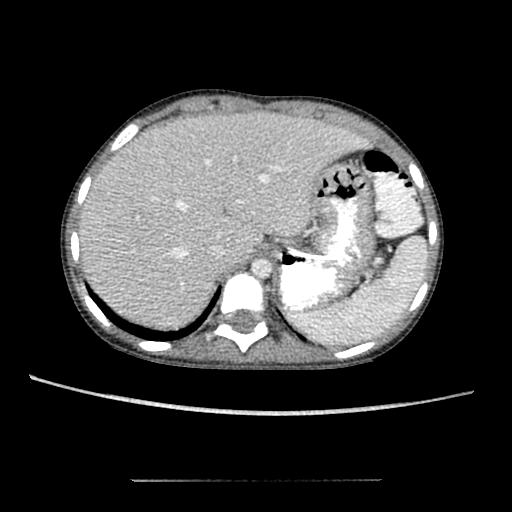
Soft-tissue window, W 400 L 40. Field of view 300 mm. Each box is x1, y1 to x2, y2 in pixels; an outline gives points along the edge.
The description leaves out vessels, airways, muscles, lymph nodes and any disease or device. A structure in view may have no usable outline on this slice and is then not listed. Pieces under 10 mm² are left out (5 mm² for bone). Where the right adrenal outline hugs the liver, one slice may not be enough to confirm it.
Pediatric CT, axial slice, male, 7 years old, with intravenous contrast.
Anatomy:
- Spinal canal: x1=232 y1=310 x2=255 y2=333
- Right lung: outline [95, 297, 98, 298, 116, 316, 122, 320, 130, 324, 134, 324, 136, 326, 140, 326, 142, 328, 158, 332, 177, 332, 193, 324, 204, 314, 204, 317, 202, 321, 193, 330, 180, 337, 165, 340, 146, 339, 135, 335, 117, 325, 102, 310, 95, 300]
- Liver: outline [252, 112, 274, 112, 317, 120, 352, 132, 370, 145, 349, 151, 323, 165, 313, 180, 304, 229, 287, 236, 266, 233, 244, 262, 216, 278, 205, 303, 189, 322, 175, 329, 161, 329, 122, 316, 92, 287, 80, 253, 82, 211, 101, 168, 116, 152, 162, 124, 192, 116]
- Spleen: outline [413, 235, 422, 236, 426, 242, 423, 278, 402, 313, 380, 333, 353, 343, 325, 343, 302, 331, 286, 315, 289, 312, 324, 308, 361, 291, 387, 269, 400, 243]
- Stomach: outline [341, 162, 359, 166, 369, 183, 373, 256, 360, 279, 342, 296, 311, 309, 285, 309, 276, 293, 276, 264, 261, 245, 268, 238, 299, 236, 310, 228, 318, 178, 323, 170]
- Large intestine: outline [367, 149, 386, 152, 407, 173, 423, 210, 424, 221, 421, 226, 394, 238, 380, 238, 376, 235, 373, 187, 360, 162, 361, 153]
- Bones: x1=71 y1=232 x2=79 y2=260; x1=78 y1=177 x2=90 y2=203; outline [85, 296, 89, 297, 97, 306, 109, 325, 105, 325, 92, 313, 86, 305]; outline [132, 124, 136, 126, 137, 131, 130, 139, 121, 146, 116, 149, 112, 149, 112, 145, 118, 136]; x1=140 y1=341 x2=170 y2=351; outline [260, 322, 263, 322, 265, 324, 267, 332, 262, 337, 252, 342, 244, 351, 240, 349, 240, 347, 234, 340, 215, 333, 215, 331, 220, 325, 227, 324, 234, 331, 240, 334, 249, 334]; x1=221 y1=274 x2=262 y2=313; x1=336 y1=342 x2=373 y2=357; x1=409 y1=164 x2=423 y2=188; x1=410 y1=283 x2=427 y2=310; x1=429 y1=222 x2=436 y2=243
- Skin surface: outline [205, 88, 264, 96, 317, 96, 338, 100, 376, 117, 415, 156, 439, 205, 443, 252, 437, 282, 427, 306, 409, 332, 389, 351, 365, 363, 330, 369, 184, 367, 149, 361, 120, 351, 102, 340, 84, 320, 70, 294, 60, 253, 62, 217, 72, 188, 97, 150, 135, 113, 173, 94]